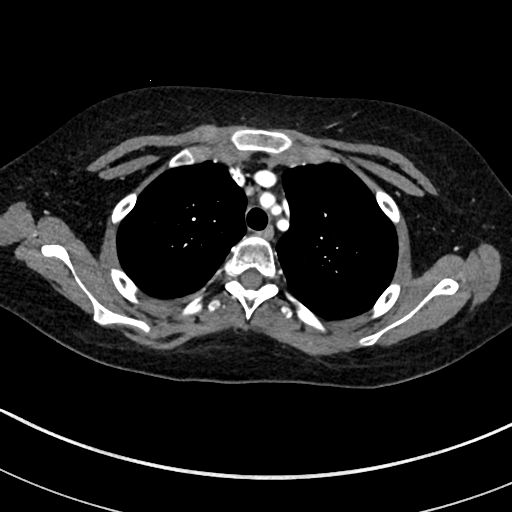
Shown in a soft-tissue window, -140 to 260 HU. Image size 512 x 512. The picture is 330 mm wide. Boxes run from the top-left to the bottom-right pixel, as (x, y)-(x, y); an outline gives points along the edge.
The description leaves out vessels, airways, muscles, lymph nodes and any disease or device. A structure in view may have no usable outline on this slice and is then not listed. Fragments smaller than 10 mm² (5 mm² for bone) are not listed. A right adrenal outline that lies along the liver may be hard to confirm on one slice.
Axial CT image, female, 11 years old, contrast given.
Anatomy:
- Right lung: outline (204, 162) (223, 166) (243, 191) (244, 219) (252, 209) (258, 208) (265, 213) (267, 222) (261, 229) (246, 223) (244, 233) (198, 289) (176, 297) (147, 293) (120, 262) (118, 229) (136, 205) (138, 197) (159, 176) (174, 168)
- Vertebral canal: (240, 269)-(261, 287)
- Esophagus: (257, 225)-(273, 240)
- Left lung: outline (325, 163) (342, 165) (362, 181) (392, 223) (397, 237) (397, 259) (388, 285) (370, 308) (341, 319) (317, 315) (292, 293) (276, 251) (279, 239) (290, 227) (290, 206) (282, 175) (297, 166)
- Bone: outline (44, 245) (60, 245) (67, 252) (75, 274) (85, 289) (98, 303) (115, 314) (145, 323) (149, 329) (145, 331) (140, 327) (128, 323) (101, 323) (95, 320) (94, 307) (92, 301) (77, 282) (71, 269) (60, 258) (55, 256) (45, 256) (41, 251) (41, 248); outline (113, 269) (119, 270) (124, 273) (133, 283) (136, 288) (133, 294) (136, 301) (131, 301) (119, 292) (111, 276) (111, 271); outline (132, 194) (135, 195) (135, 202) (133, 206) (120, 219) (114, 222) (112, 220) (114, 209) (123, 199); (170, 150)-(193, 165); (184, 298)-(200, 313); (208, 301)-(218, 311); (225, 237)-(275, 276); outline (231, 281) (236, 281) (245, 290) (254, 291) (259, 290) (267, 284) (273, 284) (277, 288) (277, 292) (271, 297) (263, 300) (247, 318) (246, 311) (241, 302) (226, 289) (226, 284); (232, 130)-(290, 152); (282, 307)-(291, 317); outline (286, 294) (297, 300) (305, 307) (319, 322) (322, 329) (311, 325) (301, 319) (298, 315) (298, 311) (300, 308) (290, 300); outline (445, 278) (450, 278) (458, 284) (458, 288) (455, 292) (452, 294) (438, 294) (432, 296) (409, 318) (384, 331) (373, 343) (363, 345) (359, 342) (362, 338) (371, 336) (383, 330) (407, 315) (416, 308) (427, 295); outline (393, 284) (399, 287) (399, 293) (394, 303) (384, 313) (374, 316) (374, 306) (376, 302) (385, 290); outline (379, 191) (386, 194) (394, 202) (399, 214) (399, 218) (397, 221) (392, 220) (379, 205) (376, 199) (376, 194)
- Body surface (skin): outline (150, 86) (205, 86) (296, 96) (381, 100) (419, 110) (453, 128) (482, 156) (511, 192) (510, 329) (454, 363) (427, 375) (393, 385) (357, 389) (304, 383) (178, 381) (131, 372) (84, 357) (2, 309) (1, 166) (93, 104) (122, 92)